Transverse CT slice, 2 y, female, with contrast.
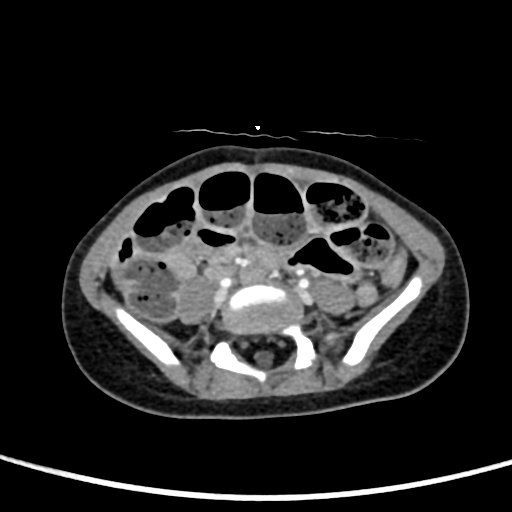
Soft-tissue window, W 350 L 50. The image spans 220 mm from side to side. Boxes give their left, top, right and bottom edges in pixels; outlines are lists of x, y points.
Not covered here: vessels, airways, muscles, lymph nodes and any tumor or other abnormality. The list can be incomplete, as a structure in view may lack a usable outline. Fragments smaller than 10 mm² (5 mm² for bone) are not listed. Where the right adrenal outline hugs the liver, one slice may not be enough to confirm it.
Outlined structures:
[{"structure": "small intestine", "location": ["outline (203, 227) (242, 234) (276, 251) (292, 250) (314, 237) (323, 237) (344, 259) (360, 270) (361, 277) (352, 283) (312, 269) (282, 267) (275, 268) (258, 282) (242, 282) (233, 276) (217, 281) (204, 277) (203, 271) (208, 266) (247, 267) (250, 261) (238, 255) (222, 261) (210, 261) (193, 254) (195, 269) (189, 278) (163, 258) (154, 255) (136, 254) (122, 266) (110, 267) (114, 254) (127, 235) (140, 252) (162, 254) (180, 250) (196, 230)"]},
{"structure": "large intestine", "location": ["outline (137, 256) (158, 258) (183, 278) (184, 285) (179, 295) (178, 314) (174, 319) (166, 322) (150, 321) (135, 314) (126, 306) (124, 297) (114, 281) (112, 271) (122, 268)", "outline (234, 170) (274, 172) (295, 182) (301, 190) (312, 182) (327, 180) (360, 192) (367, 202) (365, 219) (384, 224) (405, 250) (401, 283) (394, 288) (387, 286) (379, 270) (361, 267) (348, 260) (323, 230) (315, 228) (308, 231) (304, 241) (289, 249) (270, 247) (243, 229) (231, 231) (212, 226) (198, 227) (175, 250) (145, 252) (138, 248) (132, 226) (151, 202) (176, 187) (195, 186) (212, 174)", "left=356, top=280, right=378, bottom=306"]},
{"structure": "skeleton", "location": ["outline (119, 309) (123, 310) (163, 341) (178, 362) (165, 363) (160, 360) (120, 321) (117, 315) (117, 310)", "outline (222, 342) (227, 344) (231, 353) (239, 362) (253, 370) (262, 372) (264, 374) (264, 378) (261, 380) (254, 375) (240, 373) (218, 367) (212, 361) (211, 355) (215, 347)", "outline (260, 285) (268, 287) (270, 286) (281, 290) (284, 293) (284, 295) (280, 299) (262, 300) (258, 302) (249, 303) (238, 308) (233, 308) (231, 306) (230, 301) (232, 297) (240, 290)", "outline (291, 326) (297, 326) (301, 334) (311, 342) (314, 356) (310, 360) (311, 363) (306, 367) (295, 367) (298, 347) (297, 343) (295, 338) (291, 334) (284, 332)", "outline (414, 278) (418, 278) (421, 282) (418, 294) (398, 310) (377, 331) (369, 343) (363, 357) (357, 363) (349, 364) (345, 362) (344, 358) (352, 346) (356, 334) (371, 319) (391, 304)"]},
{"structure": "outer skin contour", "location": ["outline (220, 144) (292, 145) (331, 154) (372, 174) (441, 223) (454, 241) (463, 263) (469, 315) (462, 346) (440, 376) (410, 395) (388, 401) (307, 416) (254, 420) (188, 420) (152, 415) (113, 399) (86, 377) (69, 349) (61, 316) (63, 281) (74, 249) (88, 230) (140, 182) (192, 152)"]}]